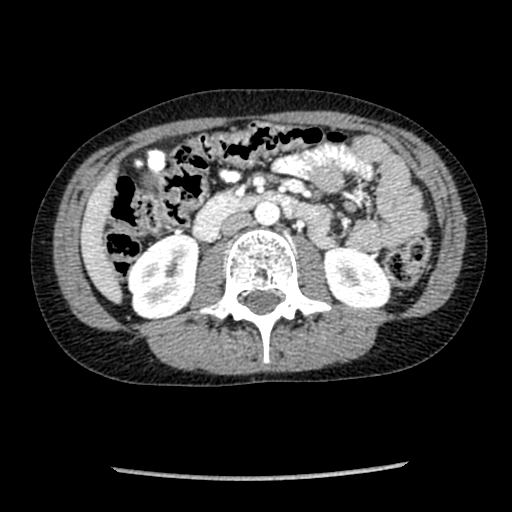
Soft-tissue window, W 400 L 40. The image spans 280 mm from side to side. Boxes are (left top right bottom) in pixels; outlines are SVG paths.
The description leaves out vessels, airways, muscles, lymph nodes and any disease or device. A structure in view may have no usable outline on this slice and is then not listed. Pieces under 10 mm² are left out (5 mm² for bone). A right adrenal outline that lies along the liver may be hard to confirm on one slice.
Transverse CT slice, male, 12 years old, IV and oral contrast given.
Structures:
| Label | Position |
|---|---|
| Liver | outline M113 170L116 171L102 228V246L120 289L121 295L118 302L109 299L96 286L86 267L81 247V227L88 201L101 181Z |
| Gallbladder | (143 171 158 190) |
| Duodenum | outline M267 191L278 192L294 198L297 201V205L293 213L289 217H286L279 203L271 199H263L251 208L238 211L227 217L220 224L217 236L213 241H202L192 235V228L198 212L208 200L216 195L227 194L235 197H243L258 195Z |
| Small intestine | (133 159 143 167); (147 150 164 171); (218 169 240 182); outline M366 134L379 138L401 157L410 179L421 191L423 208L429 215V224L423 232L413 234L395 247L365 250L346 244L350 230L359 219H370L378 224L384 222L376 208L377 178L371 181L349 172L339 191L330 192L311 181L270 167L283 156L317 146L350 144Z; (295 202 335 248) |
| Large intestine | outline M252 121L316 125L323 129L341 130L346 139L336 144L279 151L248 167L213 159L206 171L207 191L201 205L190 213L187 225L183 228L168 226L159 233L145 234L140 239V251L120 279L112 268L104 241L112 191L118 176L125 174L141 189L153 193L159 189L169 165L165 154L170 148L190 136L241 130Z; (384 235 431 287) |
| Right kidney | outline M176 234L189 236L198 248L193 293L190 299L171 315L160 318L143 317L132 305L130 271L147 249L156 242Z |
| Left kidney | outline M332 248H346L363 252L376 261L383 270L390 288L389 296L383 305L373 308L355 307L334 296L328 285L324 269V256Z |
| Bones | outline M254 230L273 232L290 244L297 264V286L300 292L308 299L324 302L330 307L307 314L297 308L291 319L282 315L276 319L269 333L267 362L264 361L262 335L254 322L244 318L236 320L230 312L220 318L201 311L216 305L225 294L227 250L242 235Z with a hole M255 286L260 289L278 288L285 294V299L271 313L257 315L236 299L239 292Z |
| Skin surface | outline M226 88L312 89L367 100L410 118L437 138L459 161L473 183L483 209L487 253L473 304L458 331L442 349L407 369L370 377L178 386L127 383L104 377L77 363L59 346L38 306L30 267L36 214L54 177L83 143L107 127L178 96Z |